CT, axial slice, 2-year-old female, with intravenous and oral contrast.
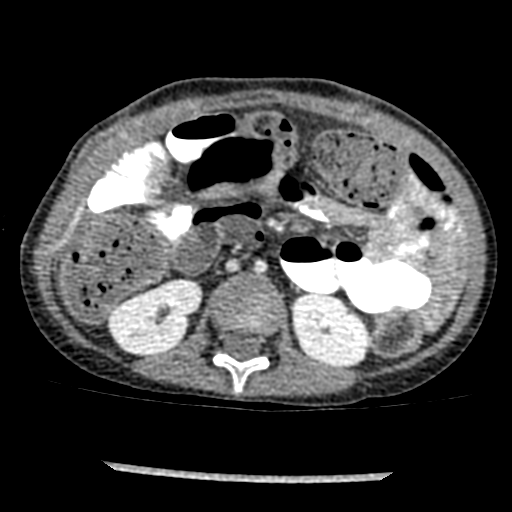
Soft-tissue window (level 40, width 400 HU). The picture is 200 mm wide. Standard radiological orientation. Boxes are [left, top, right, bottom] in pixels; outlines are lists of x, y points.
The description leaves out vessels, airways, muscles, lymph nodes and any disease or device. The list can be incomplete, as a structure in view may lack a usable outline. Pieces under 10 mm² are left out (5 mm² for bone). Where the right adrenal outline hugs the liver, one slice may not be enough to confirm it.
On this slice:
| Structure | Location |
|---|---|
| Large bowel | outline 104,212 142,214 163,237 168,248 168,264 159,281 118,300 102,322 84,324 69,314 62,301 58,262 80,220 87,215; outline 257,111 283,112 295,124 297,129 296,157 292,164 285,169 280,169 277,163 277,140 274,137 253,135 246,128 247,117 251,113; outline 333,128 359,129 403,143 403,179 387,213 379,214 347,205 314,167 310,158 311,144 318,134; [371, 306, 421, 359] |
| Small bowel | outline 218,111 233,112 250,137 271,141 273,165 278,171 285,172 301,164 305,169 304,175 335,202 371,216 386,216 394,207 408,176 410,147 432,163 455,195 470,250 461,293 433,333 427,333 422,315 409,305 394,303 370,313 357,307 343,289 324,291 302,287 279,262 280,245 290,234 314,234 328,243 335,240 363,243 367,239 367,229 363,225 330,223 283,203 263,199 262,221 267,233 266,241 255,248 224,245 210,267 189,275 176,269 166,233 146,210 132,206 103,210 90,208 88,194 91,188 121,155 185,119 |
| Right kidney | outline 175,280 191,281 198,286 201,293 197,305 184,316 186,327 182,338 175,345 154,354 139,355 123,349 108,327 108,318 112,311 131,297 |
| Vertebral canal | [222, 328, 262, 360] |
| Left kidney | outline 308,293 336,298 357,315 367,333 367,348 360,361 352,365 335,365 315,360 303,351 294,327 292,306 299,296 |
| Bone | outline 218,354 226,354 237,362 245,362 253,358 264,357 268,361 268,365 267,367 262,369 252,370 245,377 241,387 241,391 237,392 234,389 235,385 232,372 224,365 217,365 214,362 213,359 |
| Body surface (skin) | outline 206,76 303,76 338,82 404,110 434,132 455,153 477,183 489,209 497,244 497,271 491,298 477,332 448,367 426,383 399,395 339,409 312,411 141,391 84,371 50,344 30,314 20,281 20,248 24,233 48,186 78,139 95,124 161,86 |